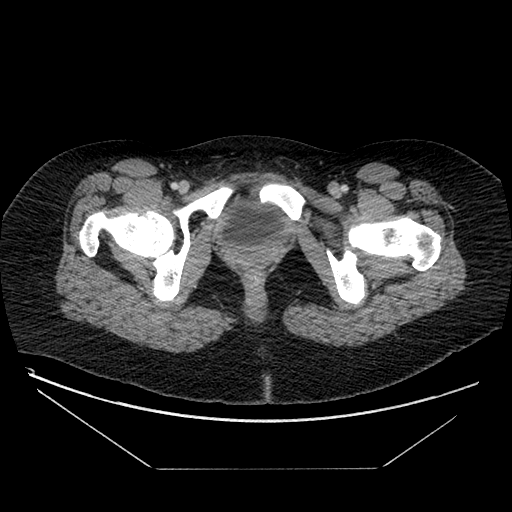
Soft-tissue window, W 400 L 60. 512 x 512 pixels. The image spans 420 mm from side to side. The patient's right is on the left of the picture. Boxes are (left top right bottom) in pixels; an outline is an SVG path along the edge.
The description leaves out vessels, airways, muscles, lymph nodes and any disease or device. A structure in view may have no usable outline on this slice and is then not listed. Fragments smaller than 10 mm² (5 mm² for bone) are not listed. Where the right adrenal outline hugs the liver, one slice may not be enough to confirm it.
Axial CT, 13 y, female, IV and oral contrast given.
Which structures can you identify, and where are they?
Urinary bladder at outline M246 199L263 200L277 205L291 221L293 231L290 240L278 247L258 250H239L218 245L213 234L219 217L229 204Z; about 22.5 cm² on this slice. Rectum at outline M245 271H262L264 274L265 305L263 315L260 319H254L250 315L248 310L246 285L244 280Z; about 5.9 cm² on this slice. The uterus and cervix are at outline M219 248L235 252H260L276 250L281 248H283V250L280 255L267 267L244 269L237 268L230 264L220 253L218 249Z; about 6.2 cm² on this slice. The right proximal femur is at outline M149 211L163 216L169 222L173 232L168 248L159 255L147 257L122 248L114 236L103 227L98 229V243L95 254L89 257L83 250L79 233L91 215L102 212L108 220H112L128 214L141 216Z; about 20.2 cm² on this slice. Left proximal femur at outline M404 218L429 228L440 237L439 254L434 263L423 271L412 265L416 257L414 255L409 253L404 255L373 253L357 247L349 241V232L363 224L386 223Z; about 20.1 cm² on this slice. Other bones: outline M221 187H226L231 192L216 218H211L201 208L193 210L187 217L190 246L182 268L179 289L172 300L162 301L153 293V281L157 273L153 262L167 250H172L175 255L178 254L183 245L184 233L180 226V219L174 212L181 210L195 200Z; outline M270 184L289 186L293 188L303 198L304 201L301 206L300 216L296 220H293L275 202L263 200L260 198L259 194L261 189L264 186Z; outline M347 250L355 254L356 269L363 276L364 280V296L357 303L348 302L340 297L327 256V252L329 251L339 262L343 259L344 254Z. Outer skin contour at outline M243 134L286 138L334 152H347L385 140H430L458 150L484 166L499 182L510 221V291L499 326L471 346L402 383L341 401L304 405L241 407L165 397L133 385L96 377L51 359L26 355L19 349L1 290V221L18 191L37 169L62 152L93 142L136 140L158 150H175Z.